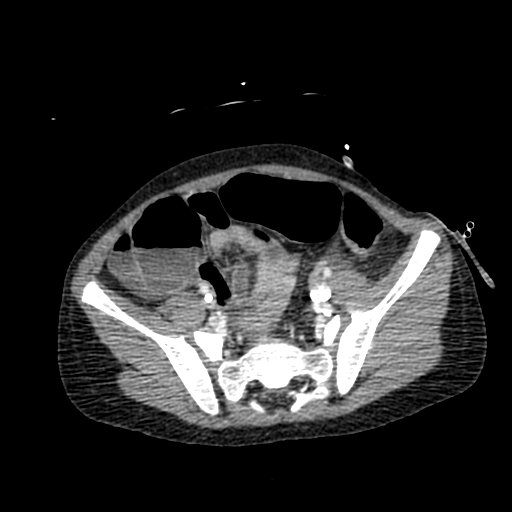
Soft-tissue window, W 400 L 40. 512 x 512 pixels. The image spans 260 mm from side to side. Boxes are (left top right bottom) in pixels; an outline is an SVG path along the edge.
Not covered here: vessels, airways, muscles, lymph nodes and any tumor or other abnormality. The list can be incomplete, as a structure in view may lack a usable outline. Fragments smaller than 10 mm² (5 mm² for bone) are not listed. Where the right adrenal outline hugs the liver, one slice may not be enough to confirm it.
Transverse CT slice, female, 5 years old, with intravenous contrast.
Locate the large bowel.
Outline M244 169L342 184L381 214L387 223L385 232L379 243L360 257L339 243L305 247L255 225L235 224L216 231L209 238L189 276L167 295L142 297L112 274L108 266L110 248L118 234L144 208L170 194L212 188Z.
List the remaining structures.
- Small bowel: outline M231 228L256 229L273 236L298 259V272L291 290L261 335H240L212 292L196 279L197 268L214 237Z
- Bone: outline M90 282H94L121 311L149 330L164 336L184 337L185 342L195 350L207 370L217 400L216 413L212 414L200 407L180 379L165 352L153 338L82 300L83 289Z; (193 331 222 361); outline M276 342L293 346L302 352H312L320 348L326 350L332 361L330 374L324 381L317 383L310 374L300 373L292 376L286 385L275 388L267 387L258 379H252L245 384L241 396L236 401L228 399L225 389L218 381V369L222 363L239 360L259 344Z; (251 402 259 408); outline M318 386L325 387L327 390V394L325 396L312 398L301 405L295 411L291 409V407L296 401V399L289 394L291 391L297 393L304 387L305 389L303 392L305 394H308L314 391Z; (324 315 340 345); outline M423 230L435 233L439 241L419 275L381 317L374 331L371 346L353 383L346 392L341 393L336 378V356L340 337L351 323V311L371 310L388 294L406 268Z
- Body surface (skin): outline M250 144H294L340 158L348 168H354L391 199L412 210L434 216L460 235L477 286L487 336L483 366L466 389L416 413L365 431L237 447L180 443L115 427L88 417L70 400L58 367V316L66 272L78 249L119 206L161 172L201 154Z